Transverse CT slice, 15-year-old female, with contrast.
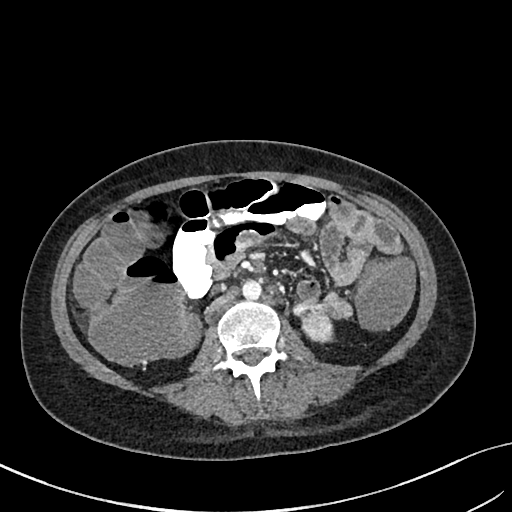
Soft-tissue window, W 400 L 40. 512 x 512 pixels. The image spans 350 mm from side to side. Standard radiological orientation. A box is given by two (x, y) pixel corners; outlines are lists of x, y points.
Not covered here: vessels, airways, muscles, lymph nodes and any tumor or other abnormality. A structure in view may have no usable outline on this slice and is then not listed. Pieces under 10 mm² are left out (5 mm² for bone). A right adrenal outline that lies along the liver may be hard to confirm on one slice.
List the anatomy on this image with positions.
Small bowel: outline (247, 177) (295, 182) (324, 194) (345, 197) (395, 228) (403, 238) (404, 250) (386, 254) (374, 247) (353, 282) (334, 285) (319, 247) (320, 231) (327, 222) (321, 219) (312, 234) (301, 236) (286, 229) (280, 230) (264, 246) (265, 259) (246, 258) (240, 261) (227, 278) (217, 281) (202, 297) (191, 298) (172, 266) (173, 244) (183, 220) (177, 199) (188, 189) (226, 185); (292, 279)-(353, 320); (300, 248)-(315, 267)
Large bowel: outline (156, 198) (170, 200) (181, 213) (181, 221) (160, 247) (147, 248) (143, 253) (159, 256) (170, 265) (183, 287) (184, 304) (200, 319) (201, 336) (195, 349) (184, 357) (156, 357) (133, 366) (122, 365) (106, 359) (90, 345) (88, 313) (74, 298) (72, 277) (85, 250) (111, 216); outline (401, 255) (408, 256) (415, 264) (416, 284) (411, 305) (404, 317) (392, 329) (369, 331) (360, 325) (354, 305) (354, 295) (360, 274) (371, 258)
Left kidney: (302, 313)-(331, 341)
Bone: outline (248, 301) (266, 305) (276, 314) (279, 321) (279, 332) (274, 348) (279, 354) (282, 352) (285, 354) (285, 358) (276, 360) (272, 372) (266, 371) (260, 376) (259, 398) (245, 373) (234, 376) (229, 367) (214, 368) (228, 358) (218, 333) (219, 322) (232, 307) with a hole (253, 345) (263, 348) (270, 347) (272, 351) (255, 366) (248, 366) (232, 358) (233, 351)
Body surface (skin): outline (214, 140) (289, 142) (344, 156) (403, 184) (437, 215) (452, 237) (467, 272) (475, 309) (475, 335) (464, 368) (430, 407) (396, 427) (348, 443) (252, 459) (197, 461) (136, 453) (94, 441) (61, 424) (41, 406) (24, 369) (20, 314) (28, 272) (46, 232) (76, 197) (115, 170) (163, 150)